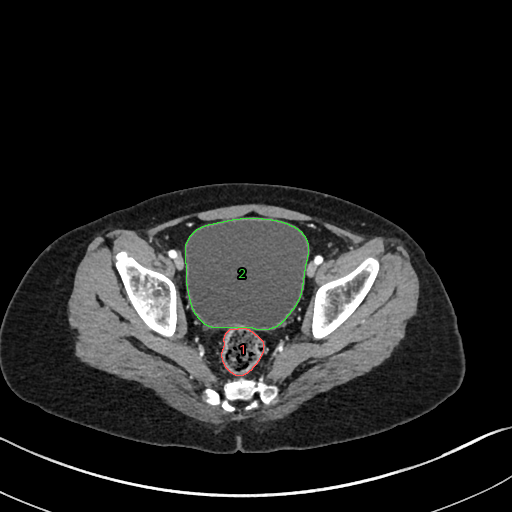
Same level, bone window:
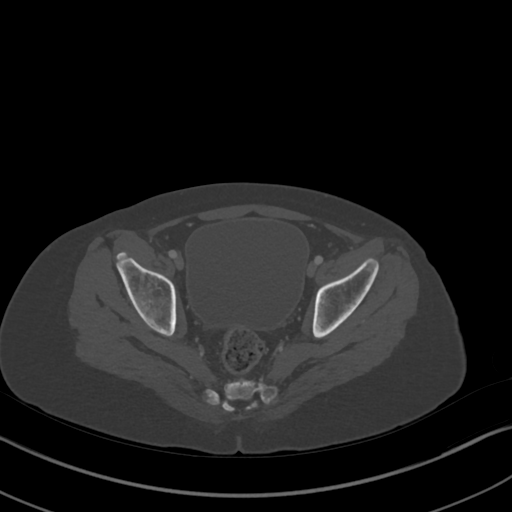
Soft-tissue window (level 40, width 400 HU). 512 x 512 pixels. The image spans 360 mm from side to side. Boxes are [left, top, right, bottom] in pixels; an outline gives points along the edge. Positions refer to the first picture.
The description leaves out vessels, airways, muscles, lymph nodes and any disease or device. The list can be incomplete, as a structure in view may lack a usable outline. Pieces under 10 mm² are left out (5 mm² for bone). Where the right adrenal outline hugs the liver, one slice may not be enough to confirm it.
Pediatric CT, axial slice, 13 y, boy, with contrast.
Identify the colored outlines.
1: rectum
2: urinary bladder
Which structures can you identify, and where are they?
[{"structure": "urinary bladder", "location": ["outline 240,218 287,223 301,231 308,243 300,297 286,318 269,329 211,327 197,317 190,303 185,263 185,244 189,236 202,226"]},
{"structure": "rectum", "location": ["[221, 328, 264, 375]"]},
{"structure": "bones", "location": ["outline 120,252 125,252 128,257 133,258 141,266 162,274 173,284 176,294 176,324 175,330 170,336 151,328 141,318 132,304 116,266 118,261 116,256", "[206, 390, 219, 404]", "[222, 402, 233, 411]", "outline 242,380 253,382 253,386 255,388 260,383 266,386 274,386 277,389 277,393 267,403 263,401 260,396 261,393 258,390 254,391 251,396 246,399 241,397 229,399 226,395 226,385 232,382", "[247, 402, 256, 409]", "outline 368,258 372,258 377,262 378,270 363,299 334,330 323,337 315,337 312,332 312,320 317,291 324,284 349,274"]},
{"structure": "skin surface", "location": ["outline 234,182 276,184 322,192 366,208 404,230 418,244 439,276 455,312 465,358 464,374 458,388 423,415 381,433 322,447 267,453 210,453 132,441 53,415 23,400 10,388 0,371 1,316 27,270 51,243 71,230 155,196 197,186"]}]